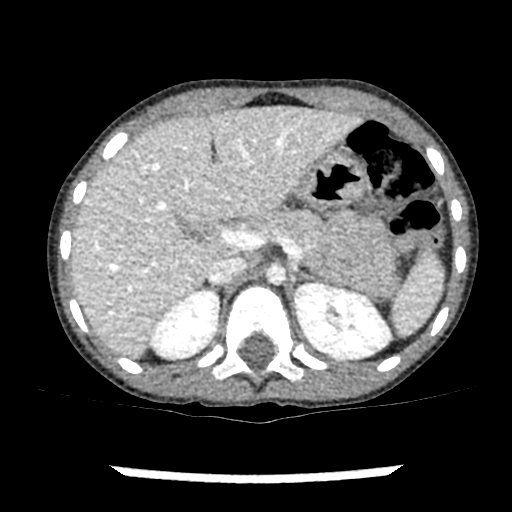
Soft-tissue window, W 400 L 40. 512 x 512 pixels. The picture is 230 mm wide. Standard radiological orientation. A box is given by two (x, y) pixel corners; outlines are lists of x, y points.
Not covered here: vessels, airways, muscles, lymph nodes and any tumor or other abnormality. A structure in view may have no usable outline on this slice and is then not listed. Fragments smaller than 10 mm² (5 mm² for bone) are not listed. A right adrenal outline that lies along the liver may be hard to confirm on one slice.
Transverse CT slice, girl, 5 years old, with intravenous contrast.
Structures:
| Structure | Location |
|---|---|
| Spinal canal | (239, 333)-(274, 369) |
| Liver | outline (276, 106) (340, 112) (357, 116) (362, 121) (325, 149) (299, 177) (283, 201) (263, 217) (230, 217) (216, 221) (205, 231) (191, 229) (187, 233) (191, 241) (199, 243) (205, 240) (236, 254) (213, 261) (207, 267) (203, 283) (169, 305) (156, 318) (142, 355) (126, 357) (111, 349) (86, 318) (76, 294) (72, 271) (77, 217) (93, 180) (109, 162) (153, 126) (237, 109) |
| Gallbladder | (189, 230)-(203, 241) |
| Spleen | outline (421, 249) (433, 250) (441, 258) (445, 269) (444, 290) (437, 307) (423, 326) (408, 337) (400, 338) (391, 328) (390, 308) |
| Stomach | outline (331, 149) (348, 152) (359, 159) (365, 171) (366, 191) (362, 199) (356, 203) (346, 207) (319, 211) (305, 203) (294, 189) (310, 167) |
| Pancreas | outline (284, 209) (304, 209) (315, 213) (323, 226) (323, 237) (321, 241) (311, 249) (306, 249) (297, 244) (294, 239) (288, 235) (272, 235) (256, 229) (236, 229) (235, 227) (235, 223) (238, 220) (245, 218) (261, 219) |
| Duodenum | (205, 226)-(219, 241) |
| Small intestine | outline (368, 193) (378, 200) (403, 204) (387, 219) (386, 229) (394, 239) (411, 236) (415, 242) (414, 248) (395, 256) (395, 270) (401, 281) (393, 296) (384, 302) (377, 302) (358, 289) (324, 280) (300, 264) (304, 252) (313, 250) (324, 240) (325, 216) (359, 204) |
| Large intestine | outline (369, 119) (381, 122) (411, 143) (431, 167) (439, 188) (436, 204) (445, 230) (440, 247) (418, 247) (410, 233) (402, 237) (390, 234) (389, 222) (405, 204) (375, 196) (369, 189) (363, 161) (341, 145) (347, 134) |
| Right kidney | outline (198, 290) (211, 290) (219, 297) (215, 333) (199, 352) (180, 360) (164, 359) (150, 346) (154, 326) (171, 306) |
| Left kidney | outline (308, 282) (336, 286) (366, 296) (391, 331) (389, 345) (370, 357) (351, 362) (338, 361) (316, 351) (300, 328) (294, 308) (294, 292) |
| Bones | (60, 231)-(71, 258); (70, 300)-(87, 331); (73, 181)-(86, 203); (103, 132)-(127, 159); (118, 358)-(141, 373); (198, 345)-(223, 367); outline (251, 289) (265, 290) (280, 302) (293, 342) (289, 351) (289, 360) (303, 371) (298, 379) (292, 380) (278, 371) (267, 368) (279, 350) (262, 329) (254, 329) (236, 348) (237, 355) (250, 371) (239, 371) (220, 379) (213, 373) (214, 368) (220, 365) (227, 355) (226, 327) (234, 302) (242, 292); (293, 344)-(326, 369); (377, 356)-(399, 371); (427, 148)-(443, 174); (431, 307)-(448, 335); (451, 199)-(462, 220); (455, 247)-(466, 272) |
| Skin surface | outline (312, 78) (358, 80) (389, 92) (419, 114) (453, 156) (469, 188) (477, 220) (475, 273) (456, 325) (440, 347) (409, 376) (389, 391) (360, 403) (319, 408) (276, 405) (215, 408) (157, 403) (127, 393) (94, 369) (77, 351) (54, 305) (48, 276) (48, 230) (52, 210) (65, 179) (89, 146) (116, 118) (168, 87) (205, 79) |